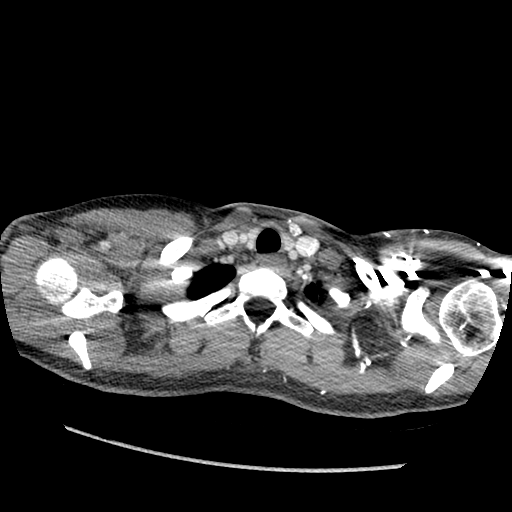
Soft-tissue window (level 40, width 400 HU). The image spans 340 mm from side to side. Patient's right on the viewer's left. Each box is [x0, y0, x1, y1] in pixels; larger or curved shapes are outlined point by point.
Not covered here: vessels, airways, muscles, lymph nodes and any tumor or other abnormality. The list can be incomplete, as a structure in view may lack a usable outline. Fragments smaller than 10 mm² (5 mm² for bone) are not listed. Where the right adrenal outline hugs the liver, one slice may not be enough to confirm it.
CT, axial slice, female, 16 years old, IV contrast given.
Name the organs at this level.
Right lung, vertebral canal, esophagus and left lung.
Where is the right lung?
At [188, 264, 235, 299].
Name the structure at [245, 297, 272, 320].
Vertebral canal.
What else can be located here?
Esophagus: [260, 254, 286, 268]
Left lung: [306, 285, 317, 298]
Bone: [36, 258, 77, 301]; [62, 287, 122, 318]; outline 75,331 81,332 85,338 86,350 90,361 89,368 86,368 84,366 78,354 69,344 69,337; outline 180,236 184,236 185,237 188,237 189,238 191,238 191,239 192,240 191,241 191,245 189,247 189,249 183,255 182,255 180,257 179,257 173,263 172,263 170,265 173,267 179,267 180,266 183,266 184,265 185,266 190,266 192,268 193,268 193,269 191,271 191,275 189,277 188,277 187,278 186,278 184,280 184,282 183,283 180,283 179,284 175,284 174,283 172,283 171,284 170,284 169,283 166,283 166,282 167,282 168,281 169,281 172,279 172,277 171,276 171,273 174,270 174,268 172,266 169,266 168,265 164,265 163,264 162,264 161,263 159,263 158,262 160,260 160,257 161,256 161,253 162,252 162,250 170,242 171,242 172,241 173,241 175,239 176,239 178,237 179,237; outline 260,268 272,270 282,279 285,284 285,295 281,302 288,310 307,322 307,317 298,306 301,302 323,318 333,332 324,333 314,328 308,337 274,319 264,331 258,333 258,327 272,315 277,306 267,296 250,293 246,294 248,298 243,302 243,309 254,325 253,330 241,314 209,325 202,315 175,321 163,311 168,302 192,302 228,288 230,293 208,311 222,308 232,303 241,293 239,282 246,271; [329, 288, 349, 307]; outline 355,257 360,258 371,265 379,282 379,285 382,288 379,295 374,295 369,288 356,276 356,263 353,259; outline 419,288 423,289 428,293 422,304 421,311 425,320 433,326 438,333 438,342 433,342 425,335 417,331 407,331 404,329 402,325 402,314 406,301 408,297; outline 443,363 452,364 453,373 434,390 427,392 425,390 425,387 431,375; outline 470,280 486,285 494,293 500,318 500,329 494,343 489,348 468,356 454,347 439,322 439,311 445,296 456,286
Body surface (skin): outline 122,194 163,194 210,206 237,202 276,206 310,214 354,233 402,228 443,230 466,236 497,252 510,254 510,297 487,364 470,394 460,404 437,411 377,419 318,413 248,393 142,397 107,393 63,379 32,363 18,348 1,296 1,231 27,214